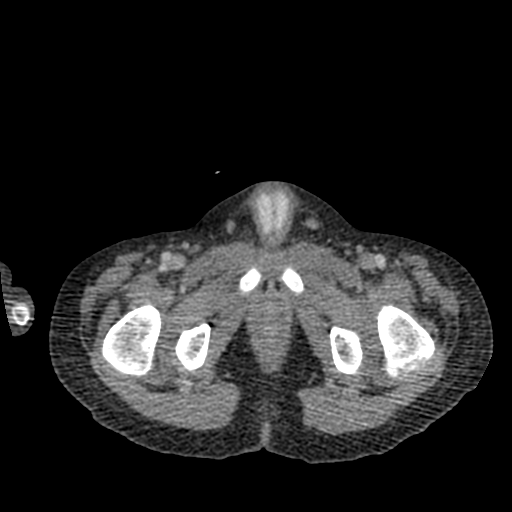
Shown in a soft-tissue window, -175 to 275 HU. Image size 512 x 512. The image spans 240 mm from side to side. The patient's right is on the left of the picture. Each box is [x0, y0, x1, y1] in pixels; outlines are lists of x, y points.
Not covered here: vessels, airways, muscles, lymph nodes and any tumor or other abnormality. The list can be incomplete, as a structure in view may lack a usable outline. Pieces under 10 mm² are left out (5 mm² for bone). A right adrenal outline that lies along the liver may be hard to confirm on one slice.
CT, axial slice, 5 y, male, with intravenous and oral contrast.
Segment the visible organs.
[{"structure": "right proximal femur", "location": ["outline 142,306 153,306 158,310 160,327 149,369 142,373 132,373 118,367 108,359 103,350 103,343 107,333 116,322"]},
{"structure": "left proximal femur", "location": ["outline 386,305 393,306 406,313 429,335 433,343 433,351 425,365 408,377 399,377 392,369 386,358 384,346 378,333 377,315 380,309"]},
{"structure": "other bones", "location": ["[175, 323, 210, 370]", "[240, 268, 260, 291]", "[282, 268, 303, 292]", "[329, 326, 362, 373]"]},
{"structure": "skin surface", "location": ["outline 267,181 286,182 312,193 360,228 409,238 446,253 465,268 483,296 491,322 492,342 479,378 443,416 387,451 329,463 301,461 261,451 214,459 163,453 139,445 102,425 56,375 48,342 50,315 63,282 80,262 122,240 188,226 233,194"]}]